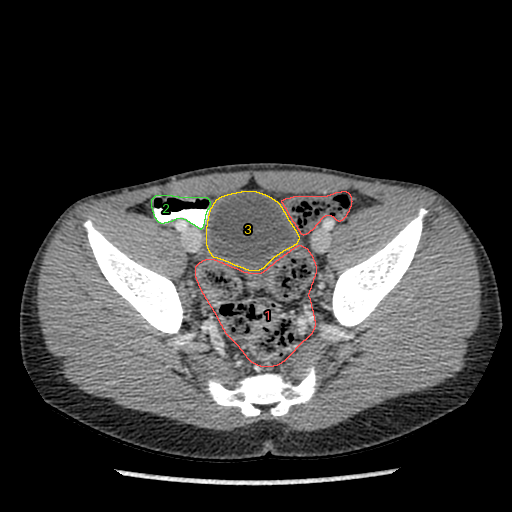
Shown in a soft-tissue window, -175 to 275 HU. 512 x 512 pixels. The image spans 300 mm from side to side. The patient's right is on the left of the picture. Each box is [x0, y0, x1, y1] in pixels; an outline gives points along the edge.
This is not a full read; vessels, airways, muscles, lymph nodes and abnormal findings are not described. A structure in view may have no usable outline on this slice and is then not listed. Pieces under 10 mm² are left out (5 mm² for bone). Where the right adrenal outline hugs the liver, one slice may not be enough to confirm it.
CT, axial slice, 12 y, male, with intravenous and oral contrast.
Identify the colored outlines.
1: large bowel
2: small bowel
3: bladder
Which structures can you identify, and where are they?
- Small bowel: outline 155,195 207,197 210,201 210,205 205,215 203,227 200,229 182,218 177,218 164,223 158,222 154,217 151,207 151,199
- Large bowel: outline 298,245 308,249 316,265 308,294 315,326 284,361 273,366 260,366 251,362 225,333 198,285 195,266 202,260 214,259 244,272 260,273; outline 341,191 346,191 351,196 351,206 346,216 338,221 332,216 326,215 312,230 303,235 300,233 281,202 281,200 293,196 326,196
- Bladder: outline 241,191 256,191 277,201 299,236 296,244 275,256 259,270 248,270 213,257 206,245 206,226 213,203 221,196
- Bone: outline 87,222 90,222 113,246 130,259 173,284 182,308 182,319 175,332 168,333 155,328 108,282 90,245 85,225; outline 311,372 315,376 314,390 311,396 306,401 292,404 282,415 274,415 272,413 272,410 277,405 275,402 256,403 254,407 258,410 258,413 256,415 246,415 237,406 219,404 209,389 209,384 214,382 228,390 235,390 243,380 266,374 278,376 284,383 297,386; outline 422,209 425,212 421,216 419,241 407,269 398,282 359,323 355,325 341,323 334,314 332,304 339,277 345,270 365,261 389,243 420,215; [491, 256, 502, 257]
- Body surface (skin): outline 263,162 317,166 426,186 441,194 458,210 489,258 491,255 503,256 489,258 501,308 499,332 485,368 466,400 426,428 360,453 305,460 262,457 236,463 191,461 133,448 88,429 54,408 39,391 24,363 19,318 22,293 34,256 61,214 78,200 99,192 201,168